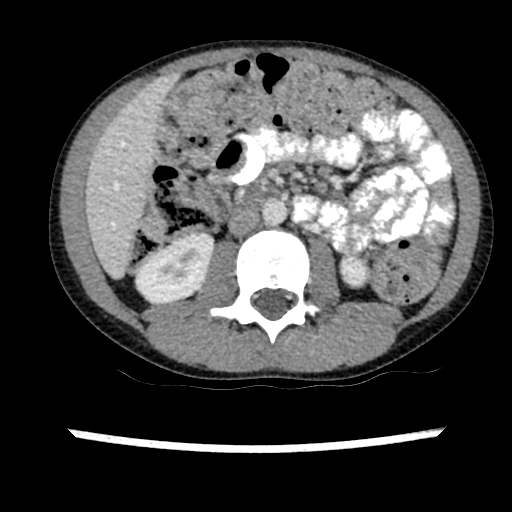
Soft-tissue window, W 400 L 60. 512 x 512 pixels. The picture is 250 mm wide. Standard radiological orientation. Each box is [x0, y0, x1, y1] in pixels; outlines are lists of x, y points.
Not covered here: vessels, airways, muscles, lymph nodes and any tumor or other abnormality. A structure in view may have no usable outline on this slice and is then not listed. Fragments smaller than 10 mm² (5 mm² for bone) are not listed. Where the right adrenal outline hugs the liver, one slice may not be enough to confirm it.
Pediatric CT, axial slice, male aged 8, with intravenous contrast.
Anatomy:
| Structure | Location |
|---|---|
| Liver | outline 171,73 178,73 178,77 159,113 141,213 125,270 120,278 115,279 102,266 89,232 85,190 90,162 103,133 130,99 153,80 |
| Large bowel | outline 257,52 272,52 317,64 350,78 367,76 391,90 397,104 394,108 372,108 358,115 347,131 334,135 321,131 304,135 291,127 276,124 236,128 227,136 245,146 242,168 234,173 219,174 209,170 205,173 212,187 228,191 232,206 229,217 216,232 197,231 184,235 150,256 134,273 129,273 128,263 154,163 160,116 168,96 179,82 203,69; outline 408,237 422,240 441,252 442,274 435,287 421,300 410,305 396,305 383,300 373,290 371,272 386,248 |
| Right kidney | outline 199,233 209,234 214,241 207,272 199,288 191,295 175,301 155,303 147,300 136,286 135,280 139,269 166,247 182,238 |
| Small bowel | outline 400,107 414,109 427,121 451,164 456,216 447,249 421,237 407,235 389,244 375,239 361,255 340,253 332,245 327,230 319,223 290,221 290,207 295,196 347,198 365,179 396,165 400,161 398,157 368,168 360,158 354,169 329,163 287,160 271,167 258,180 232,190 215,186 208,179 208,173 234,176 244,169 247,146 241,139 230,136 236,130 279,126 306,138 314,133 340,136 349,133 365,113 378,108 395,110 |
| Duodenum | [234, 187, 246, 205] |
| Left kidney | outline 346,255 361,258 368,263 370,273 368,283 365,287 361,289 350,289 341,281 338,272 338,266 340,259 |
| Bone | outline 268,230 291,234 305,248 309,273 303,287 302,300 307,306 317,308 312,314 308,311 304,313 302,324 287,324 277,333 273,342 256,321 242,324 235,317 212,315 210,312 212,308 231,306 237,299 240,287 235,272 240,248 252,236 with a hole 263,287 281,287 295,292 299,297 298,303 278,320 268,320 249,301 250,296 |
| Body surface (skin) | outline 225,40 311,41 371,58 428,89 453,114 471,140 483,166 491,197 493,236 487,267 474,295 460,314 434,337 399,360 365,375 333,381 208,381 185,377 140,358 104,335 77,309 60,283 49,242 50,192 58,157 77,120 106,88 136,68 178,50 |